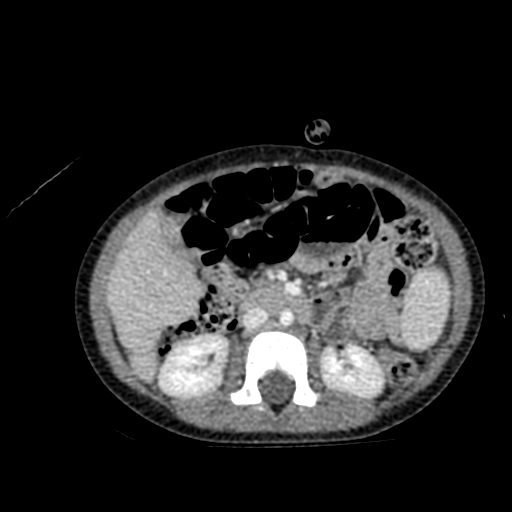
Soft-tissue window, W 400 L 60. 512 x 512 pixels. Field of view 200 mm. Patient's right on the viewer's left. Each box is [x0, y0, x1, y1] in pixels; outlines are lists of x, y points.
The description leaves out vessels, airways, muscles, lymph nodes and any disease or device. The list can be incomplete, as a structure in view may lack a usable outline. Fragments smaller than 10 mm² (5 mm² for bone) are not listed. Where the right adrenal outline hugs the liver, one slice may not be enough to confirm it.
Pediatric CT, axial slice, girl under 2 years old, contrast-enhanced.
Anatomy:
Liver: outline 151,209 157,212 161,235 169,249 192,268 199,284 199,294 188,313 160,330 156,342 155,371 152,379 145,382 136,376 120,342 110,314 106,287 122,242 140,217
Right kidney: outline 208,333 223,336 229,345 223,379 218,388 206,395 189,399 165,394 160,389 158,377 166,356 185,340
Large intestine: outline 280,164 309,166 335,180 323,181 314,191 272,205 263,214 233,227 227,233 229,265 249,283 235,309 237,327 232,332 199,332 186,336 160,356 162,333 196,311 202,290 200,262 180,242 182,220 165,208 165,199 188,186 228,172; outline 376,186 391,190 414,208 425,218 435,234 437,251 433,259 415,271 404,270 396,259 374,197 373,189; [378, 343, 417, 388]
Small intestine: outline 336,182 358,182 368,188 393,259 407,277 398,314 400,342 386,337 376,342 335,343 314,331 312,294 335,284 358,282 366,272 366,258 359,249 355,251 357,264 353,268 312,275 297,271 290,265 262,267 247,272 238,269 230,259 232,234 252,227 289,202
Duodenum: outline 259,289 269,289 283,296 294,296 306,300 311,305 311,318 306,322 301,321 286,304 277,310 270,310 259,306 253,306 245,311 239,312 238,308 244,299 253,291
Spinal canal: [260, 371, 292, 403]
Left kidney: outline 348,343 366,349 379,362 384,373 385,384 382,392 376,397 361,398 340,393 328,388 323,382 320,373 322,351 327,345 332,345 337,351 340,351
Spleen: outline 433,265 441,266 447,275 451,294 449,314 440,336 423,351 415,352 406,345 402,337 402,303 413,277
Bones: outline 264,333 285,334 299,340 303,345 308,386 317,395 312,406 300,405 293,401 296,382 292,376 277,366 268,369 257,379 256,384 261,398 259,403 235,404 232,401 231,394 240,390 245,382 250,344 257,336
Skin surface: outline 257,143 341,148 387,162 411,174 444,199 463,220 479,251 485,275 485,308 479,333 467,358 434,401 411,418 365,443 310,448 211,447 158,427 125,406 97,377 80,343 73,307 75,279 84,252 105,218 135,190 174,166 226,148